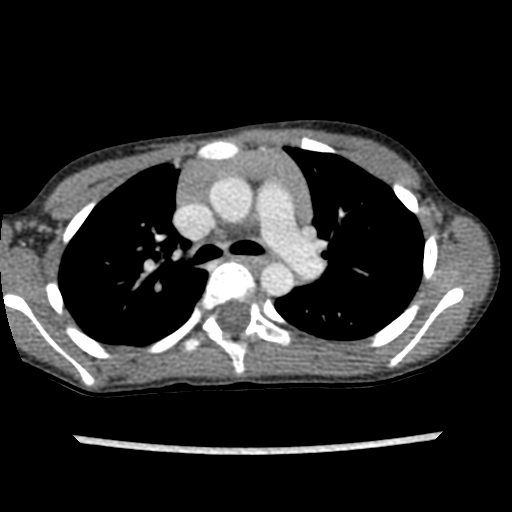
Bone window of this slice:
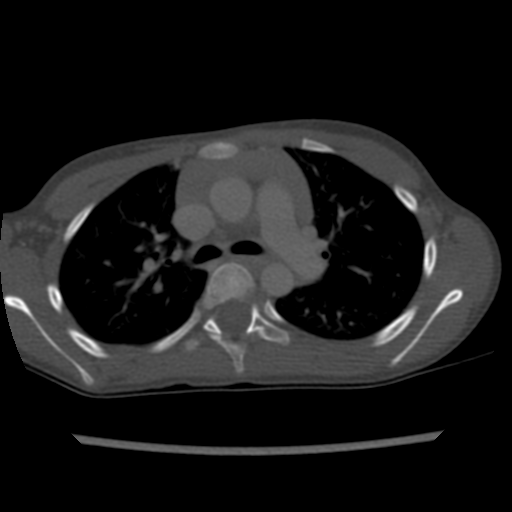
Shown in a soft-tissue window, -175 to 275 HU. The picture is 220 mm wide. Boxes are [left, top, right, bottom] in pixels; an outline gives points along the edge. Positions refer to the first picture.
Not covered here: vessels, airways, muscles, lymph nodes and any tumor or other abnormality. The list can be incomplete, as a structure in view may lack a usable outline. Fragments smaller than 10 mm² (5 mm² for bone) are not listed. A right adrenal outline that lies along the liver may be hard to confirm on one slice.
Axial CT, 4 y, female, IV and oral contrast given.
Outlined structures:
Right lung: outline 160,166 167,166 176,173 170,218 174,245 168,251 165,242 171,235 152,231 150,245 157,257 149,256 143,261 135,285 140,285 166,262 179,261 204,272 205,283 189,315 175,329 146,343 105,342 90,335 66,305 59,281 61,263 71,241 103,200 141,172; area 30.0 cm². Thymus at outline 263,147 279,149 301,172 312,209 312,219 307,225 298,225 293,201 287,188 275,180 251,180 238,174 227,174 212,184 208,199 204,203 181,205 177,201 178,183 188,160 228,158 246,150; area 8.5 cm². Vertebral canal at [216, 299, 251, 334]. Esophagus at [232, 255, 270, 279]. The left lung is at outline 298,150 332,154 357,166 385,184 419,225 423,252 417,287 394,318 368,335 348,339 322,337 288,321 276,308 278,299 296,288 318,281 328,269 331,256 334,233 322,234 318,228 308,181 293,156; area 31.5 cm². The bone is at outline 7,294 16,295 23,299 33,314 33,316 45,332 69,357 79,364 91,376 93,379 92,383 88,384 83,380 77,368 46,340 36,325 27,315 18,309 8,306 5,303 4,297; [46, 283, 62, 313]; outline 91,203 93,204 93,206 86,217 75,232 65,241 63,235 70,222 82,209; [67, 328, 108, 357]; outline 196,309 200,313 199,318 184,335 166,349 158,352 151,351 154,345 182,327 191,318; [199, 141, 237, 159]; [203, 263, 254, 308]; outline 212,316 222,332 222,338 225,341 241,346 245,350 242,359 242,371 238,372 236,370 233,363 234,360 231,355 221,345 212,339 209,336 208,332 203,328 203,325 206,320; outline 253,304 257,305 259,313 265,319 287,333 289,341 286,344 264,339 260,337 256,332 250,334 247,334 245,332 251,320 251,308; [263, 300, 283, 321]; [301, 138, 333, 151]; outline 414,305 417,306 417,309 413,319 401,333 382,345 375,346 372,344 374,342 376,335 380,331; outline 456,287 461,288 463,291 461,299 442,310 433,319 413,347 398,362 394,365 391,365 391,360 402,351 415,337 442,298 451,289; [394, 184, 418, 212]; [423, 236, 437, 278]. Body surface (skin): outline 292,120 347,122 389,136 405,147 436,184 489,231 499,257 497,286 480,319 452,350 418,370 376,383 180,385 107,395 86,393 36,368 25,359 1,306 1,219 26,204 63,167 91,152 140,140.